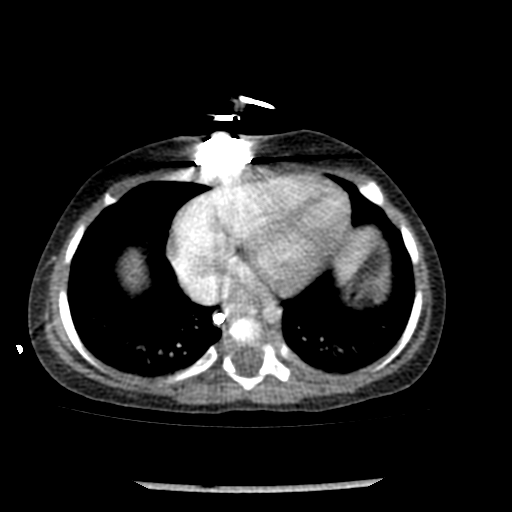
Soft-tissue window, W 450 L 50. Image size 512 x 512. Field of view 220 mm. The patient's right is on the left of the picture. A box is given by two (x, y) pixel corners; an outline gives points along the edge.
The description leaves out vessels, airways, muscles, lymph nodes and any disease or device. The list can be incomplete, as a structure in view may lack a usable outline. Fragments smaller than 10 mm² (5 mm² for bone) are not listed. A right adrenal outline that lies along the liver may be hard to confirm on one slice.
CT, axial slice, girl under 2 years old, IV and oral contrast given.
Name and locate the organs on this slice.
- Right lung: outline (147, 182) (190, 182) (204, 186) (205, 190) (188, 199) (173, 214) (160, 248) (166, 264) (157, 262) (156, 248) (151, 242) (139, 240) (126, 244) (113, 258) (110, 267) (113, 283) (119, 294) (131, 301) (164, 283) (174, 284) (191, 302) (209, 308) (210, 322) (220, 331) (217, 340) (194, 361) (164, 371) (149, 367) (148, 358) (144, 365) (139, 366) (113, 363) (99, 357) (80, 336) (68, 301) (72, 260) (84, 234) (104, 209) with a hole (159, 348) (166, 352) (172, 348) (174, 357) (162, 359) (156, 353)
- Liver: (121, 249)-(143, 286); outline (366, 226) (372, 226) (379, 234) (379, 239) (372, 250) (342, 284) (337, 277) (334, 266) (335, 252) (343, 240) (351, 232)
- Heart: outline (300, 173) (327, 178) (343, 191) (349, 203) (345, 232) (328, 260) (313, 275) (282, 295) (253, 301) (221, 293) (204, 281) (175, 276) (171, 226) (186, 202) (209, 191)
- Esophagus: (213, 307)-(232, 327)
- Spinal canal: (232, 344)-(263, 375)
- Left lung: outline (333, 177) (351, 182) (383, 211) (398, 230) (411, 262) (414, 284) (409, 316) (395, 343) (375, 360) (344, 372) (329, 371) (307, 363) (287, 344) (282, 331) (282, 302) (295, 297) (327, 274) (333, 280) (340, 300) (357, 310) (382, 305) (392, 291) (392, 255) (388, 242) (373, 223) (353, 223) (348, 193)
- Large intestine: (346, 270)-(371, 299)
- Skeleton: outline (62, 291) (65, 294) (69, 315) (75, 333) (81, 344) (82, 349) (90, 358) (91, 361) (83, 356) (75, 347) (68, 337) (64, 328) (59, 311) (59, 295); (65, 226)-(83, 262); (105, 195)-(114, 203); outline (212, 348) (215, 351) (216, 357) (208, 367) (198, 373) (181, 379) (175, 379) (178, 375) (190, 369) (205, 355) (207, 355); outline (268, 344) (272, 347) (275, 358) (289, 370) (288, 378) (285, 381) (281, 380) (272, 373) (266, 373) (260, 381) (251, 388) (246, 389) (224, 369) (224, 359) (228, 356) (234, 367) (234, 373) (237, 376) (244, 378) (257, 377) (260, 374) (259, 371) (264, 361) (265, 352) (263, 347); (229, 318)-(258, 341); (280, 345)-(287, 356); (360, 182)-(382, 204); outline (418, 292) (421, 294) (421, 306) (413, 331) (402, 348) (390, 360) (379, 367) (397, 349) (401, 343); (402, 226)-(418, 262)
- Outer skin contour: outline (302, 130) (336, 138) (374, 162) (405, 196) (431, 239) (443, 275) (445, 312) (435, 353) (414, 382) (382, 397) (322, 412) (178, 414) (95, 401) (66, 388) (46, 370) (29, 340) (30, 289) (38, 262) (56, 224) (74, 195) (94, 173) (128, 152) (172, 138) (220, 131) (275, 134)